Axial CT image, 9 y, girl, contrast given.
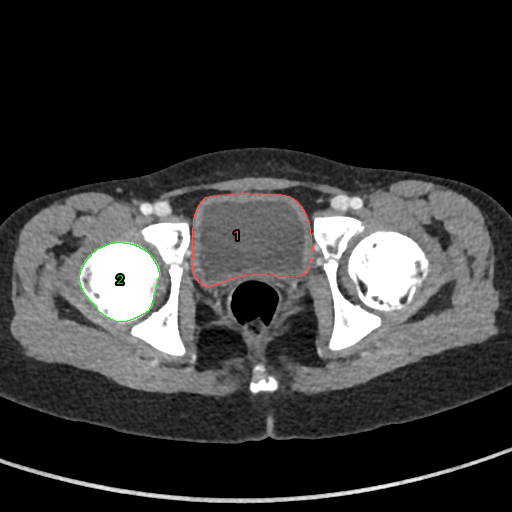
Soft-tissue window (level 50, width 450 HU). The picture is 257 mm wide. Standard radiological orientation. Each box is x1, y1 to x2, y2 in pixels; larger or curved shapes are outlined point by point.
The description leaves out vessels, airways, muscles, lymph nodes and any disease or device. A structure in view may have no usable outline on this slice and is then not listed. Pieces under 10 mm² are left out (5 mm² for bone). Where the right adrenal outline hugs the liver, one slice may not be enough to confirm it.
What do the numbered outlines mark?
1: urinary bladder
2: right femoral head
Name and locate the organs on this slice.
Right femoral head: outline [112, 242, 130, 243, 144, 249, 153, 258, 159, 271, 149, 310, 127, 321, 115, 321, 99, 312, 83, 292, 78, 277, 91, 253]
Urinary bladder: outline [241, 193, 285, 195, 302, 207, 309, 223, 312, 246, 306, 273, 300, 276, 245, 275, 209, 287, 198, 282, 191, 263, 196, 209, 205, 197]
Rectum: outline [244, 278, 267, 280, 277, 288, 280, 295, 281, 305, 279, 312, 269, 331, 262, 337, 254, 337, 247, 333, 232, 321, 228, 313, 228, 293, 235, 283]
Left femoral head: outline [382, 231, 399, 232, 410, 238, 422, 250, 428, 262, 428, 269, 419, 289, 401, 309, 382, 310, 366, 305, 360, 299, 348, 270, 348, 262, 356, 246, 367, 236]
Other bones: outline [165, 222, 185, 223, 189, 230, 189, 242, 180, 263, 181, 278, 177, 296, 177, 329, 184, 348, 180, 355, 160, 351, 132, 333, 136, 324, 159, 310, 170, 297, 172, 287, 170, 267, 157, 248, 147, 241, 142, 233, 148, 226]; x1=251 y1=379 x2=276 y2=391; outline [330, 216, 354, 218, 362, 225, 362, 229, 348, 240, 336, 260, 335, 280, 339, 292, 347, 301, 379, 319, 377, 327, 352, 345, 342, 349, 333, 349, 330, 346, 334, 328, 334, 301, 324, 268, 327, 259, 314, 236, 314, 221, 317, 218]; x1=350 y1=282 x2=356 y2=290
Skin surface: outline [246, 147, 291, 149, 355, 166, 448, 178, 481, 190, 510, 210, 510, 388, 424, 419, 347, 437, 268, 440, 218, 446, 132, 437, 103, 427, 53, 417, 1, 399, 1, 219, 47, 194, 95, 182, 140, 176, 201, 154]